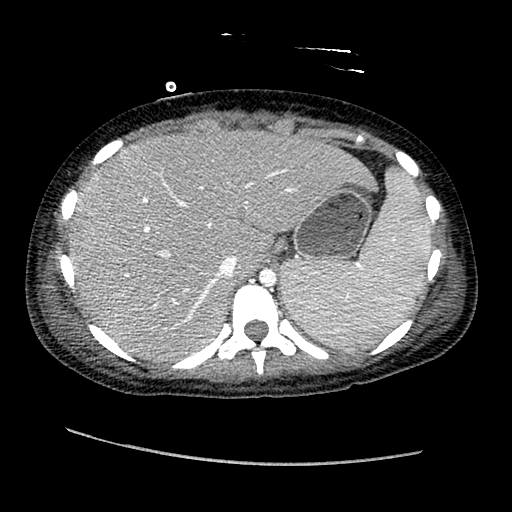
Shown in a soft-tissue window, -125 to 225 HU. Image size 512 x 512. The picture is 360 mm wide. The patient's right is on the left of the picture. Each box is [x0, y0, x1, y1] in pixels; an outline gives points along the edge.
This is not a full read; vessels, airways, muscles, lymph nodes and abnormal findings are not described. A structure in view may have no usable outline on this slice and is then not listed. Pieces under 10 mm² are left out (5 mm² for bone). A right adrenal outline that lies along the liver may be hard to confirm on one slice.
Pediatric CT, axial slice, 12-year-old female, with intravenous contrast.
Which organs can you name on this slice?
Liver, spinal canal, spleen and stomach.
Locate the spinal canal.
At [244, 320, 267, 340].
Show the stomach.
Outline 341,190 356,194 370,208 369,223 357,249 347,257 301,255 295,244 298,225 319,203.
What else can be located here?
Liver: outline 220,130 264,130 332,146 360,161 374,177 377,187 371,190 345,183 318,199 281,235 264,262 235,288 223,324 208,343 176,357 134,353 98,326 82,301 70,254 70,231 77,202 92,175 133,142 160,135
Spleen: outline 391,161 399,165 412,181 428,217 430,249 423,281 408,312 377,344 353,351 337,349 310,336 291,317 282,294 282,267 291,259 354,261 386,199 386,167
Bones: [60, 255, 74, 285]; [61, 191, 78, 218]; outline 91,325 94,325 101,329 132,360 121,357 102,345 91,332 89,328; outline 117,140 121,142 120,147 103,161 94,163 94,159 97,153 108,144; outline 247,285 262,287 271,296 279,312 278,327 283,320 287,320 306,341 323,350 327,356 314,357 295,343 293,344 295,351 288,355 275,346 263,346 261,342 270,327 264,320 253,319 248,321 241,331 245,338 254,343 252,347 239,349 230,359 220,358 218,347 212,355 192,368 174,367 178,362 209,345 219,335 224,324 227,324 231,331 220,344 225,343 233,335 234,298 238,290; [252, 351, 265, 373]; outline 408,320 411,322 408,330 395,343 377,353 372,353 392,331; outline 398,152 402,152 407,155 415,163 418,169 416,175 412,175 408,172 398,161 396,157 396,154; [425, 196, 440, 221]; [427, 249, 441, 279]
Skin surface: outline 232,88 289,90 350,102 399,124 436,156 459,196 477,271 475,310 467,329 453,346 421,365 338,391 243,399 121,393 86,379 48,352 30,322 24,281 34,218 61,164 88,135 127,110 183,92